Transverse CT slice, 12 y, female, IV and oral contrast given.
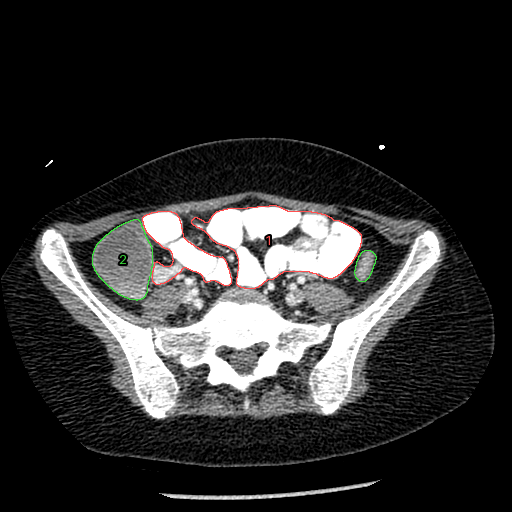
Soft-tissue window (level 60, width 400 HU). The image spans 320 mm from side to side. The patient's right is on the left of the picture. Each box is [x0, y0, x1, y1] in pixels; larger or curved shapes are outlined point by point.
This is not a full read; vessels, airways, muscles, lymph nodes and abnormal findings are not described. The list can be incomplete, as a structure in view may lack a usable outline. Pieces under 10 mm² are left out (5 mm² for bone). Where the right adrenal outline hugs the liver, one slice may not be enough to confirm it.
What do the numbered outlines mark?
1: small intestine
2: large intestine
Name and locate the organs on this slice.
Large intestine: outline 133,219 140,221 152,248 152,266 147,292 143,298 137,300 129,299 114,291 98,276 92,265 92,254 96,244 111,230; [354, 250, 376, 281]; 16.1 cm²
Small intestine: outline 157,211 176,213 181,223 183,236 189,242 211,255 222,256 227,263 231,283 223,285 214,280 205,282 199,273 184,267 168,281 155,284 152,281 154,262 157,261 164,266 169,266 173,260 171,252 156,242 146,232 143,225 142,217; outline 269,205 288,211 325,214 353,227 361,234 356,256 333,278 308,271 284,271 255,288 238,286 235,252 213,241 191,220 197,217 207,222 219,210; 47.9 cm²
Bones: outline 52,229 63,239 75,268 95,297 127,322 149,328 153,341 156,339 155,327 159,330 190,326 201,321 219,301 267,305 285,320 317,327 327,323 329,331 320,342 306,346 296,362 282,361 274,374 251,381 243,390 225,382 212,384 208,380 210,366 207,363 187,367 180,361 181,353 165,354 155,345 156,355 178,387 174,404 163,417 154,417 136,392 131,368 120,343 96,314 43,262 41,240 44,233 with a hole 260,341 267,342 269,347 258,360 252,375 238,375 214,353 221,345 239,349; outline 426,231 432,232 437,238 437,260 370,328 356,354 350,388 336,409 324,413 313,397 309,383 311,370 327,353 338,324 361,313 391,285 405,265 416,239
Skin surface: outline 249,137 296,139 339,150 387,174 427,201 455,232 489,299 494,343 487,363 467,398 444,417 386,445 344,457 273,467 204,468 98,453 63,423 32,379 16,344 1,297 1,274 32,228 58,206 169,152 203,142